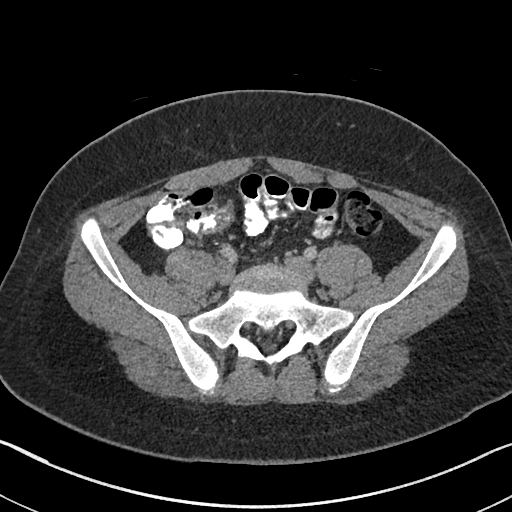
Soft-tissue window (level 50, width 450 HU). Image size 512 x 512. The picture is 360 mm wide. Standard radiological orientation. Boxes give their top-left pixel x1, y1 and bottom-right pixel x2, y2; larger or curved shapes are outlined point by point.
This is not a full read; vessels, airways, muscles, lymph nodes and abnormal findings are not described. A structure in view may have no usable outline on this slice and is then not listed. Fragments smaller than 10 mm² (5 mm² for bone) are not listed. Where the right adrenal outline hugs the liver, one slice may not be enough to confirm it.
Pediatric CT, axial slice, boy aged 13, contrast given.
Structures:
[{"structure": "large bowel", "location": ["outline [200, 186, 210, 186, 214, 191, 214, 198, 211, 202, 197, 207, 186, 214, 185, 238, 183, 242, 173, 249, 163, 249, 156, 245, 148, 236, 146, 230, 145, 217, 148, 209, 162, 194]", "x1=341 y1=190 x2=384 y2=238"], "area": "area 20.4 cm²"},
{"structure": "small bowel", "location": ["x1=186 y1=197 x2=236 y2=238", "outline [249, 172, 273, 172, 293, 186, 335, 188, 339, 193, 339, 217, 335, 223, 335, 232, 328, 239, 313, 238, 309, 231, 317, 214, 298, 210, 287, 219, 268, 222, 264, 231, 257, 236, 247, 235, 241, 223, 244, 206, 238, 192, 238, 181, 242, 175]"], "area": "area 30.0 cm²"},
{"structure": "bone", "location": ["outline [90, 219, 97, 224, 109, 254, 128, 287, 145, 303, 174, 315, 194, 342, 211, 359, 218, 375, 211, 388, 204, 390, 190, 379, 163, 323, 114, 283, 99, 266, 81, 236, 83, 225]", "outline [236, 290, 261, 294, 297, 291, 311, 303, 350, 312, 353, 318, 346, 326, 334, 330, 317, 344, 308, 341, 299, 351, 269, 363, 264, 359, 239, 355, 233, 343, 220, 347, 207, 334, 189, 327, 190, 320, 223, 305] with a hole [283, 319, 293, 320, 297, 326, 296, 332, 272, 356, 265, 358, 255, 346, 238, 334, 239, 327, 247, 320, 267, 328]", "outline [443, 226, 451, 227, 455, 234, 455, 247, 450, 255, 427, 279, 376, 316, 349, 377, 343, 383, 331, 384, 326, 379, 325, 370, 334, 349, 366, 310, 392, 300, 407, 287, 421, 267]"]},
{"structure": "body surface (skin)", "location": ["outline [230, 90, 320, 92, 363, 100, 417, 124, 471, 170, 489, 193, 510, 231, 510, 395, 478, 409, 454, 425, 384, 451, 304, 465, 251, 465, 174, 461, 115, 447, 37, 413, 1, 385, 1, 277, 14, 259, 32, 210, 51, 178, 83, 147, 139, 114, 178, 100]"]}]